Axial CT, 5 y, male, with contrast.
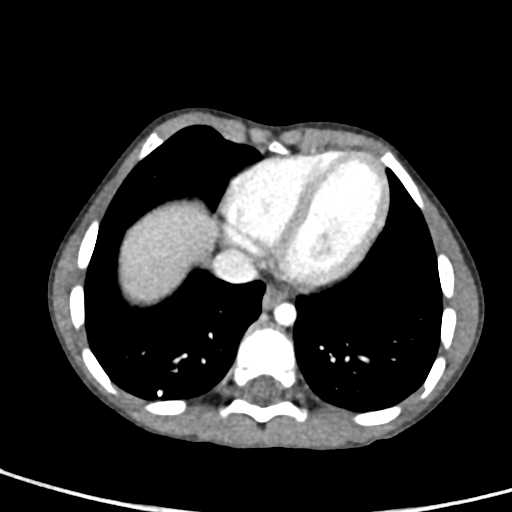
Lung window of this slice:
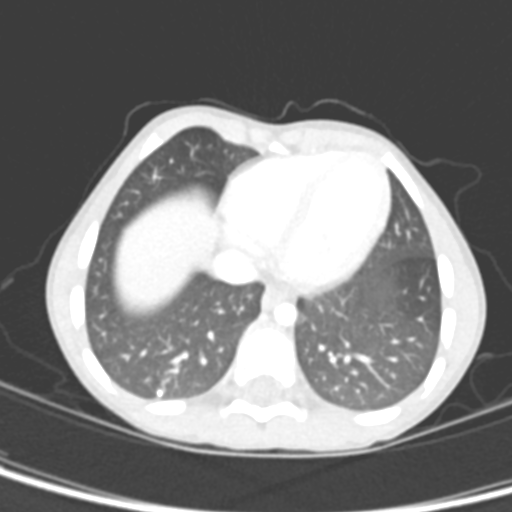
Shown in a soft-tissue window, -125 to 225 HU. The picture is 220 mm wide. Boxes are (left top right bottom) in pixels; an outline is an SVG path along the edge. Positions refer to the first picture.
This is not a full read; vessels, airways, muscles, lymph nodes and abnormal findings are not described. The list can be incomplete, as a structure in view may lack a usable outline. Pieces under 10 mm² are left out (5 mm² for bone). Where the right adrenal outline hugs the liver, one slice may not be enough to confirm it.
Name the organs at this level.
Spinal canal, right lung, left lung, heart, esophagus and liver.
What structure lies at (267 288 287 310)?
Esophagus.
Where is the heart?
Outline M338 151L361 152L377 159L383 168L389 192L383 225L359 263L337 281L306 291L237 262L224 242L219 221L221 200L232 179L269 158Z.
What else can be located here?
- Spinal canal: (249 377 279 404)
- Right lung: outline M191 126L210 128L227 142L252 148L257 156L244 161L227 176L213 203L199 189L184 191L150 205L123 228L113 268V283L119 302L124 310L134 314L153 312L167 304L195 272H204L233 286L260 282L263 292L259 313L241 333L227 370L206 391L188 397H166L165 386L170 380L166 377L153 397H141L120 386L92 350L86 328V278L100 225L124 181L157 148Z with a hole M183 351L189 355L180 363V371L175 375L167 374L165 372L171 366L169 361Z
- Left lung: outline M389 170L419 209L431 238L441 290L439 342L429 371L415 390L387 407L360 411L322 399L307 382L298 364L294 344V325L298 317L296 300L299 296L319 294L345 281L366 258L388 217Z
- Liver: outline M175 200H196L203 204L216 221L213 248L166 296L147 305L132 303L124 295L119 276L124 239L144 215Z
- Skeleton: (70 286 83 327); (78 222 97 267); outline M85 349H87L93 355L107 376L110 385L115 391L114 393L108 391L88 369L83 359V351Z; (140 133 162 157); (146 401 184 414); outline M237 399L243 400L249 404L256 405L261 408L275 405L281 402H289L301 412H304L305 418L300 421L291 415L277 414L266 421H258L251 415L243 412H229L223 416L221 412Z; outline M264 329L277 331L291 344L293 353V366L291 370L294 380L289 386H285L272 375L266 373L250 378L241 385L235 379L238 354L242 343L256 330Z; (270 142 286 153); (355 407 399 425); outline M388 152L402 167L415 185L421 198V206L414 200L394 171L381 160L382 157Z; (422 358 445 397); (438 255 454 296); (441 309 456 347)
- Outer skin contour: outline M189 109L220 111L269 124L336 122L362 128L391 144L441 204L475 264L483 293L484 315L477 345L464 371L448 393L415 423L390 437L348 451L222 447L177 440L137 426L104 403L77 374L58 340L48 307V279L57 249L79 212L143 130L162 116Z